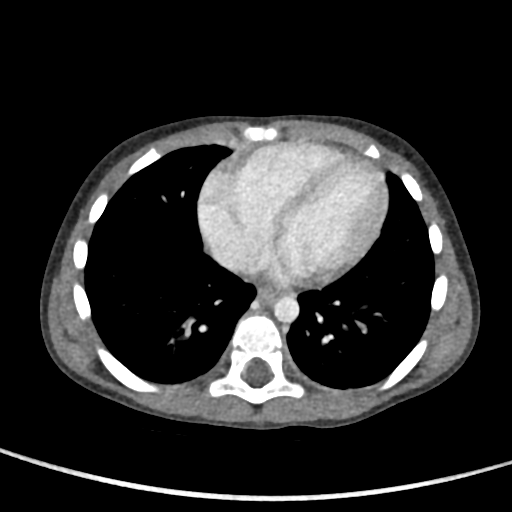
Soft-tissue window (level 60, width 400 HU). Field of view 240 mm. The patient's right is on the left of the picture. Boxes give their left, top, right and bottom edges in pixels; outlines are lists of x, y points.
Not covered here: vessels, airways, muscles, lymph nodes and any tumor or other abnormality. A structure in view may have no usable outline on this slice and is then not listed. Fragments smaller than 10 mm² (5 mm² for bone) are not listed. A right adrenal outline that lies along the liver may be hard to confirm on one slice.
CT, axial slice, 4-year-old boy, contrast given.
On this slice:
The right lung is at outline (213, 145) (226, 148) (228, 153) (209, 170) (195, 201) (201, 250) (218, 266) (251, 285) (255, 294) (235, 322) (227, 344) (212, 366) (183, 381) (153, 381) (138, 375) (116, 357) (96, 328) (85, 283) (90, 239) (108, 203) (132, 176) (176, 150) with a hole (192, 313) (197, 321) (190, 338) (174, 346) (168, 345) (169, 338). Heart: outline (280, 140) (310, 140) (349, 150) (370, 161) (386, 185) (385, 214) (370, 246) (348, 269) (319, 285) (285, 287) (248, 279) (218, 262) (202, 239) (198, 201) (210, 173) (238, 150). The spinal canal is at outline (253, 362) (261, 362) (268, 369) (268, 378) (263, 383) (253, 384) (250, 383) (245, 377) (245, 371) (247, 366). The esophagus is at left=258, top=287, right=278, bottom=304. Left lung: outline (390, 176) (400, 180) (427, 231) (433, 257) (429, 313) (415, 344) (388, 373) (365, 385) (356, 387) (347, 379) (343, 387) (333, 387) (302, 370) (288, 346) (288, 333) (300, 316) (298, 297) (305, 292) (321, 292) (336, 284) (364, 259) (382, 234) (390, 211) with a hole (363, 303) (370, 306) (359, 312) (357, 317) (374, 332) (363, 336) (350, 320) (350, 331) (344, 332) (339, 320) with a hole (315, 310) (321, 312) (326, 320) (322, 326) (315, 320) with a hole (371, 311) (381, 311) (389, 322) (371, 318) with a hole (326, 331) (331, 331) (336, 339) (322, 349) (317, 339). The bones are at left=73, top=240, right=87, bottom=268; left=73, top=284, right=89, bottom=319; left=89, top=195, right=106, bottom=222; outline (100, 349) (104, 350) (111, 355) (139, 379) (154, 387) (155, 390) (138, 391) (128, 387) (121, 382) (105, 366) (98, 353) (98, 350); left=129, top=148, right=159, bottom=173; outline (253, 316) (264, 316) (276, 328) (281, 346) (272, 350) (274, 352) (278, 350) (281, 353) (283, 377) (290, 384) (298, 385) (303, 390) (299, 397) (280, 395) (254, 403) (234, 394) (225, 393) (213, 396) (210, 393) (211, 384) (227, 376) (232, 364) (232, 352) (243, 350) (239, 345) (233, 344) (239, 324) with a hole (254, 356) (264, 359) (274, 373) (274, 378) (261, 388) (251, 388) (239, 377) (245, 363); left=245, top=128, right=276, bottom=140; left=365, top=145, right=379, bottom=157; outline (422, 341) (425, 341) (426, 346) (421, 357) (402, 378) (389, 387) (384, 388) (383, 386) (395, 369); left=402, top=174, right=422, bottom=200; left=429, top=224, right=442, bottom=253; left=431, top=276, right=447, bottom=309. The skin surface is at outline (285, 114) (336, 115) (369, 122) (402, 138) (429, 165) (459, 224) (479, 293) (477, 335) (460, 367) (435, 387) (349, 425) (265, 431) (155, 417) (98, 395) (66, 375) (44, 342) (40, 294) (58, 230) (92, 169) (123, 141) (171, 122) (212, 115).